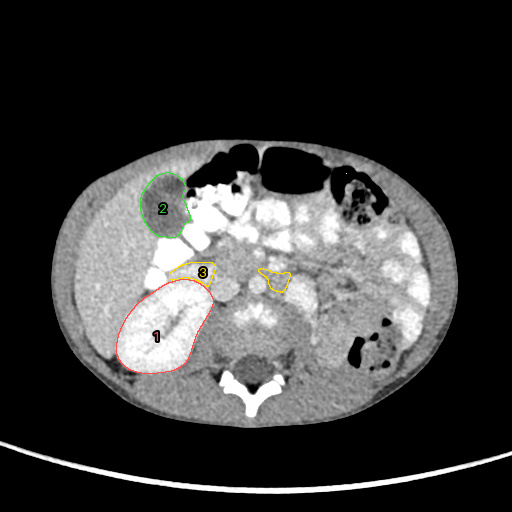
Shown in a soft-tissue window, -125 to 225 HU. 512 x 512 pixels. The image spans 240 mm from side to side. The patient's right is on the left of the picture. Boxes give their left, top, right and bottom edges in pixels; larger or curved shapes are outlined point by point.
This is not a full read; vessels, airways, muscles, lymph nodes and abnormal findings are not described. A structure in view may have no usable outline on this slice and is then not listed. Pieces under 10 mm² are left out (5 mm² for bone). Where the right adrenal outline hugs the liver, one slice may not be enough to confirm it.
Transverse CT slice, male, 5 years old, with contrast.
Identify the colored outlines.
1: right kidney
2: gallbladder
3: duodenum
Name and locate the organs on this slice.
| Label | Position |
|---|---|
| Liver | outline (202, 151) (208, 152) (208, 157) (188, 174) (161, 171) (141, 190) (139, 212) (157, 245) (145, 269) (142, 294) (123, 318) (113, 354) (106, 358) (90, 341) (75, 300) (75, 260) (82, 233) (104, 202) (128, 180) (177, 156) |
| Gallbladder | outline (165, 172) (173, 173) (182, 178) (185, 184) (182, 196) (190, 215) (190, 220) (183, 225) (180, 233) (175, 237) (158, 236) (153, 233) (144, 222) (140, 211) (140, 197) (145, 187) (156, 175) |
| Stomach | outline (273, 144) (299, 146) (322, 156) (330, 168) (326, 187) (315, 195) (301, 197) (277, 195) (264, 190) (259, 184) (261, 150) |
| Pancreas | outline (234, 249) (248, 250) (260, 264) (254, 273) (243, 283) (232, 278) (222, 270) (214, 261) (214, 258) (217, 255) |
| Duodenum | outline (189, 262) (212, 262) (215, 265) (215, 270) (208, 286) (195, 279) (187, 277) (172, 280) (169, 279) (169, 273) (171, 271) (178, 266); outline (260, 268) (267, 269) (277, 273) (289, 272) (290, 276) (285, 289) (282, 292) (280, 292) (270, 288) (266, 277) (258, 271) (258, 269) |
| Small intestine | outline (326, 189) (339, 219) (345, 224) (367, 228) (384, 222) (404, 223) (415, 235) (430, 280) (430, 298) (423, 325) (410, 347) (400, 350) (402, 337) (398, 327) (389, 315) (382, 315) (377, 327) (356, 333) (351, 338) (346, 355) (336, 368) (325, 368) (316, 361) (310, 349) (304, 315) (297, 307) (284, 301) (282, 294) (293, 277) (302, 275) (321, 285) (327, 298) (333, 287) (344, 287) (350, 283) (345, 267) (332, 261) (310, 261) (258, 245) (202, 255) (258, 193) (266, 192) (283, 198) (309, 198) |
| Large intestine | outline (242, 142) (253, 143) (259, 149) (255, 194) (208, 247) (171, 269) (167, 281) (145, 292) (144, 279) (158, 247) (158, 238) (177, 238) (192, 220) (184, 197) (187, 190) (185, 177) (218, 150); outline (337, 161) (356, 166) (374, 177) (386, 190) (404, 218) (396, 223) (383, 221) (368, 226) (357, 226) (343, 221) (334, 205) (328, 185) (332, 167); outline (383, 317) (389, 317) (399, 332) (399, 358) (392, 375) (381, 381) (371, 382) (350, 369) (345, 361) (354, 337) (359, 334) (373, 332) (380, 326) |
| Right kidney | outline (179, 279) (200, 283) (213, 298) (211, 310) (197, 332) (188, 359) (171, 371) (141, 373) (128, 369) (116, 354) (117, 337) (125, 318) (144, 297) (162, 285) |
| Skeleton | outline (226, 372) (228, 372) (250, 394) (254, 394) (263, 385) (272, 380) (277, 375) (282, 378) (282, 383) (279, 392) (268, 396) (258, 406) (254, 415) (250, 416) (246, 413) (246, 406) (243, 400) (238, 395) (233, 393) (227, 393) (224, 390) (221, 384) (221, 379) (223, 374); left=237, top=307, right=273, bottom=324 |
| Outer skin contour | outline (206, 138) (340, 148) (390, 169) (432, 205) (451, 238) (458, 290) (447, 332) (433, 356) (415, 376) (377, 403) (341, 419) (241, 430) (177, 421) (142, 410) (117, 395) (77, 358) (60, 329) (51, 294) (54, 245) (69, 208) (91, 182) (134, 158) (178, 142) |